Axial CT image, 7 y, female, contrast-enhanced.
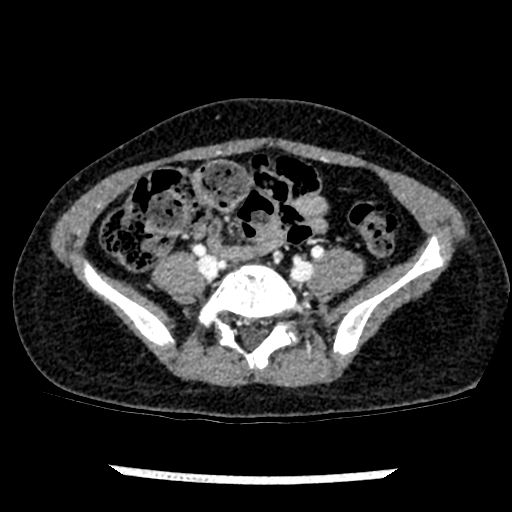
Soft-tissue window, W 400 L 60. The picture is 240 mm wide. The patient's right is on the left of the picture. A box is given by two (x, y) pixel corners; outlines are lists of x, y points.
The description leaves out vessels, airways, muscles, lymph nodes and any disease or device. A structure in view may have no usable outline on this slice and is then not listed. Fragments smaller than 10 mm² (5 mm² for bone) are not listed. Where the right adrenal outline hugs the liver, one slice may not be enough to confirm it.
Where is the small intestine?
Outline (163, 192) (169, 192) (174, 195) (181, 202) (185, 209) (186, 222) (184, 228) (180, 231) (160, 231) (154, 226) (150, 220) (150, 205) (153, 199); outline (261, 151) (288, 152) (316, 168) (322, 177) (321, 195) (328, 203) (324, 216) (330, 229) (324, 235) (310, 237) (297, 246) (284, 245) (243, 261) (220, 261) (211, 253) (206, 240) (223, 239) (234, 246) (245, 245) (247, 241) (230, 214) (205, 203) (194, 180) (194, 170) (200, 164) (219, 158) (236, 161) (247, 168) (248, 157).
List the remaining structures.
- Large intestine: outline (163, 166) (188, 170) (208, 215) (201, 224) (191, 226) (184, 204) (173, 192) (164, 190) (156, 194) (149, 203) (147, 219) (158, 232) (172, 235) (175, 240) (157, 264) (147, 271) (134, 274) (101, 248) (100, 226) (104, 218) (128, 198) (138, 179); (208, 217)-(222, 237); outline (363, 200) (383, 201) (388, 205) (388, 210) (398, 220) (399, 231) (395, 237) (394, 250) (387, 257) (380, 258) (373, 255) (368, 250) (362, 235) (348, 223) (347, 213) (349, 208) (352, 204)
- Skeleton: outline (86, 264) (88, 264) (102, 280) (116, 291) (154, 315) (166, 328) (173, 341) (160, 345) (147, 338) (135, 325) (133, 320) (116, 303) (98, 292) (89, 284) (84, 271); outline (248, 265) (259, 265) (271, 269) (292, 291) (295, 296) (295, 305) (260, 317) (247, 317) (226, 309) (218, 311) (215, 317) (233, 332) (233, 340) (241, 352) (220, 343) (222, 333) (214, 320) (206, 325) (199, 317) (219, 284) (231, 272); outline (278, 325) (286, 326) (285, 332) (291, 332) (295, 337) (295, 340) (292, 340) (288, 344) (280, 346) (271, 352) (267, 357) (268, 362) (264, 367) (259, 368) (255, 365) (253, 367) (250, 367) (245, 354) (250, 354) (258, 347); outline (433, 236) (436, 238) (440, 247) (439, 255) (443, 260) (442, 264) (409, 280) (380, 301) (370, 312) (353, 350) (345, 354) (334, 351) (333, 346) (338, 328) (348, 312) (363, 301) (381, 293) (403, 277) (420, 258)
- Outer skin contour: outline (234, 98) (293, 99) (342, 110) (396, 139) (445, 172) (463, 189) (510, 269) (510, 301) (491, 353) (473, 385) (451, 397) (407, 407) (302, 417) (234, 418) (146, 411) (81, 397) (58, 387) (36, 367) (17, 330) (12, 292) (22, 250) (49, 201) (83, 168) (145, 130) (191, 108)